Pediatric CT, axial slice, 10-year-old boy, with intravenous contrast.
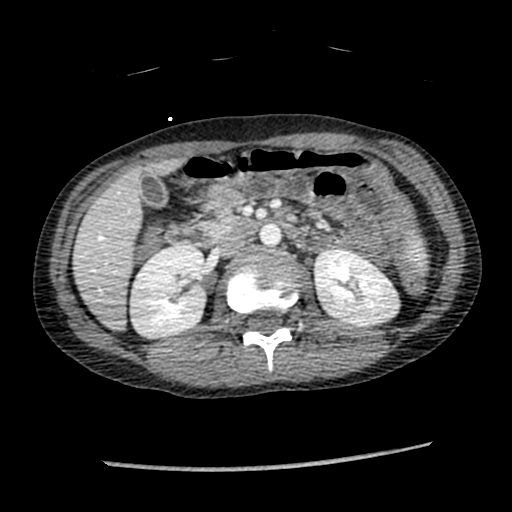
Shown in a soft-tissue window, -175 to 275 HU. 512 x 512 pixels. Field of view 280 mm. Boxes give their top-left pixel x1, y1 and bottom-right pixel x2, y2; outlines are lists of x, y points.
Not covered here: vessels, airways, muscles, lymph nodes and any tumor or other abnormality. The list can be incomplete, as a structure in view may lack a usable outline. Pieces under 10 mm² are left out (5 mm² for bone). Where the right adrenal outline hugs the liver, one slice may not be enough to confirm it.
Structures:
| Structure | Location |
|---|---|
| Spinal canal | x1=249 y1=310 x2=281 y2=334 |
| Liver | outline [176, 157, 185, 161, 168, 173, 160, 175, 145, 171, 137, 179, 141, 224, 133, 246, 127, 283, 125, 327, 118, 332, 112, 331, 91, 313, 74, 281, 72, 252, 80, 223, 91, 204, 119, 177, 143, 164]; 24.0 cm² |
| Gallbladder | x1=139 y1=173 x2=167 y2=207; 2.2 cm² |
| Pancreas | outline [228, 215, 238, 217, 229, 230, 220, 238, 213, 239, 203, 230, 200, 223, 201, 222]; 1.7 cm² |
| Duodenum | x1=165 y1=222 x2=212 y2=248; outline [244, 218, 249, 218, 257, 222, 272, 219, 297, 227, 310, 226, 325, 236, 326, 245, 314, 253, 306, 252, 296, 246, 280, 225, 273, 222, 263, 223, 250, 235, 224, 244, 222, 239, 239, 220]; 7.1 cm² |
| Small intestine | outline [321, 169, 356, 170, 365, 175, 377, 197, 381, 236, 391, 262, 389, 267, 381, 268, 347, 247, 333, 246, 328, 235, 338, 226, 320, 209, 292, 199, 268, 197, 212, 209, 201, 209, 197, 204, 197, 195, 213, 184]; 23.2 cm² |
| Large intestine | x1=136 y1=221 x2=162 y2=263; outline [245, 147, 353, 150, 379, 159, 414, 207, 418, 230, 409, 232, 400, 240, 400, 249, 415, 275, 425, 281, 423, 291, 414, 296, 406, 292, 384, 236, 381, 200, 361, 169, 296, 169, 211, 180, 188, 179, 181, 174, 191, 155, 221, 154]; 24.7 cm² |
| Right kidney | outline [178, 244, 194, 246, 203, 254, 200, 285, 206, 293, 206, 299, 201, 318, 195, 326, 177, 335, 149, 339, 143, 337, 130, 320, 132, 284, 147, 260, 163, 248]; 17.5 cm² |
| Left kidney | outline [328, 249, 348, 250, 358, 254, 388, 278, 397, 290, 400, 301, 399, 310, 393, 318, 379, 325, 360, 326, 334, 319, 323, 310, 314, 283, 314, 263, 317, 255]; 15.2 cm² |
| Bones | outline [248, 273, 252, 275, 251, 281, 257, 292, 265, 294, 276, 291, 278, 292, 276, 297, 281, 301, 290, 299, 294, 295, 295, 298, 291, 303, 285, 307, 276, 305, 274, 303, 264, 303, 247, 311, 241, 311, 237, 309, 231, 304, 230, 293, 232, 289, 232, 284, 238, 278]; outline [280, 328, 289, 328, 291, 339, 288, 341, 281, 341, 276, 345, 272, 353, 272, 368, 270, 370, 268, 368, 268, 359, 264, 349, 258, 344, 251, 343, 246, 346, 244, 345, 243, 336, 247, 332, 255, 331, 263, 336, 268, 337] |
| Skin surface | outline [276, 113, 332, 116, 395, 132, 417, 143, 444, 168, 469, 209, 481, 252, 478, 290, 455, 330, 419, 359, 368, 381, 329, 389, 274, 391, 240, 397, 189, 398, 133, 387, 98, 375, 65, 354, 50, 339, 40, 322, 34, 302, 33, 275, 36, 249, 46, 216, 67, 182, 106, 152, 173, 124, 222, 116] |